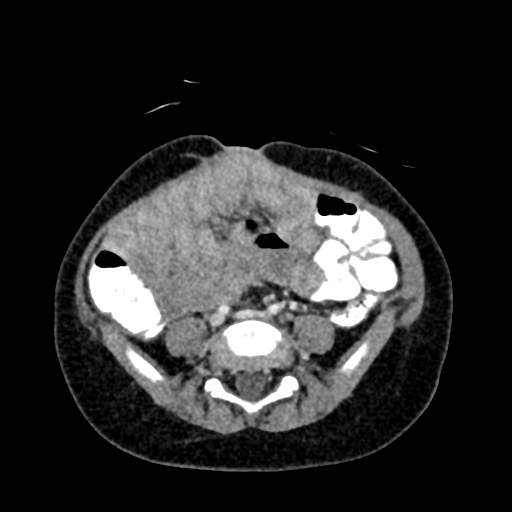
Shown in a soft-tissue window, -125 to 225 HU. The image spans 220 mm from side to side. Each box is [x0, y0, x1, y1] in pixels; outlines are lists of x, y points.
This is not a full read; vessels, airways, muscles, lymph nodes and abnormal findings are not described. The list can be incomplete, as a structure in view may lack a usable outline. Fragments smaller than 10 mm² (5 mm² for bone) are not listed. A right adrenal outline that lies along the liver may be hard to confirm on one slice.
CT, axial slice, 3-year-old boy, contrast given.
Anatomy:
The small intestine is at outline 234,155 258,161 304,185 350,200 373,215 389,237 399,269 397,284 384,291 367,289 344,300 310,300 278,283 255,281 249,283 232,304 221,305 207,315 186,314 166,321 152,288 121,254 103,247 102,240 130,212. The large intestine is at outline 99,248 120,255 153,294 164,322 162,329 153,337 141,339 96,309 89,288 88,269 93,254; outline 366,291 380,292 383,293 384,296 376,304 369,316 360,324 350,328 345,328 333,322 328,317 327,314 329,312 353,302. Bones at [128, 350, 161, 380]; outline 286,376 291,376 296,380 297,388 293,389 290,395 270,401 262,405 255,411 251,412 246,410 239,403 221,397 213,396 211,394 211,391 208,391 205,388 206,382 214,378 219,381 221,386 227,393 244,402 253,405 275,392 280,386 283,378; [224, 320, 281, 355]; [343, 344, 366, 369]. Skin surface: outline 189,135 208,136 242,146 286,141 353,154 385,176 433,233 447,262 452,282 449,344 429,404 415,422 388,445 358,459 305,469 189,469 153,463 119,449 103,438 79,410 63,377 54,342 54,291 62,258 89,211 129,165 153,148.